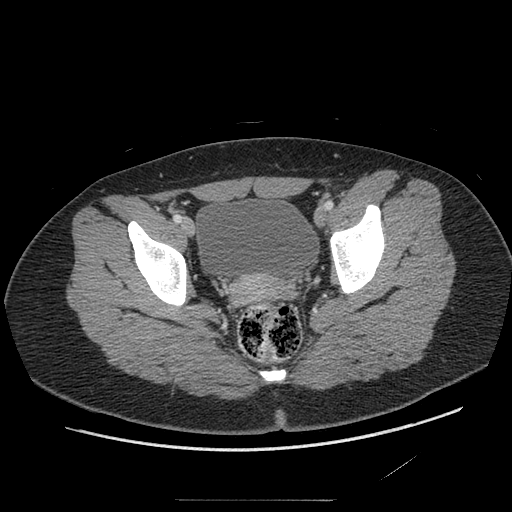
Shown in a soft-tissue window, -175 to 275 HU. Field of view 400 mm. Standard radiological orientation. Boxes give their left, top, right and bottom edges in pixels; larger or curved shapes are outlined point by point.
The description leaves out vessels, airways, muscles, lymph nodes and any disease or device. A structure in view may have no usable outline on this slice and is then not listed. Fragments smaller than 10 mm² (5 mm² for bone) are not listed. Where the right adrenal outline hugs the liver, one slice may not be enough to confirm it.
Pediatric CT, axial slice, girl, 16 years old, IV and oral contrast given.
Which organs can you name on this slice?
Bladder, rectum and uterus with cervix.
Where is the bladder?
Outline (256, 198) (288, 202) (302, 215) (319, 243) (314, 262) (304, 272) (290, 276) (255, 271) (225, 276) (208, 273) (200, 260) (196, 233) (198, 211) (208, 204).
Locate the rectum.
Outline (261, 302) (290, 303) (295, 307) (299, 316) (302, 328) (301, 344) (295, 354) (283, 363) (258, 363) (248, 358) (238, 345) (237, 325) (241, 314) (249, 306).
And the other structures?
Uterus with cervix: left=236, top=274, right=289, bottom=302
Bone: outline (132, 221) (137, 223) (153, 240) (172, 247) (183, 257) (186, 266) (186, 294) (182, 304) (178, 306) (169, 304) (151, 290) (135, 261) (135, 252) (128, 233) (128, 225); left=260, top=370, right=285, bottom=381; outline (369, 205) (377, 206) (380, 211) (384, 248) (373, 277) (359, 289) (347, 293) (342, 289) (337, 276) (330, 239) (336, 231) (346, 230) (356, 225)
Body surface (skin): outline (276, 136) (328, 140) (396, 154) (446, 172) (474, 194) (511, 252) (509, 296) (485, 365) (453, 385) (376, 419) (325, 431) (285, 433) (278, 430) (255, 437) (209, 437) (135, 425) (89, 411) (41, 388) (30, 375) (20, 354) (5, 303) (12, 273) (39, 230) (83, 190) (110, 174) (195, 146)